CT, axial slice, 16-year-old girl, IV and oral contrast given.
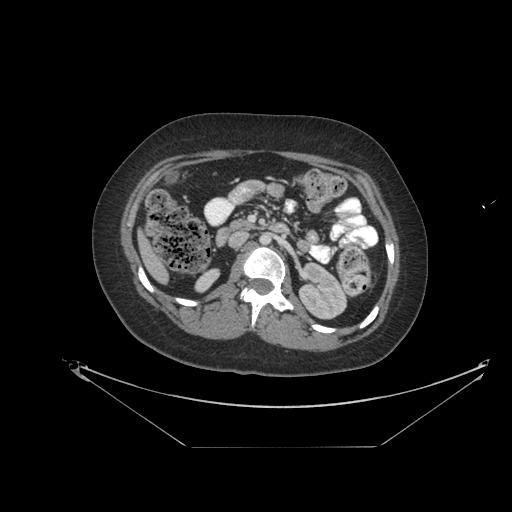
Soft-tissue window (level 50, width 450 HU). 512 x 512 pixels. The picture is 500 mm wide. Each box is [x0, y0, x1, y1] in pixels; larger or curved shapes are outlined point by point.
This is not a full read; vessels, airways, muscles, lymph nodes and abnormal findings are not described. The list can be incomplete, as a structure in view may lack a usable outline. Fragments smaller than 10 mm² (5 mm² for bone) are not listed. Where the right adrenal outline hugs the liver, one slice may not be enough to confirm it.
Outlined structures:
The liver is at outline 138,228 140,228 144,233 154,254 167,271 168,280 166,284 163,284 156,280 147,270 142,259 138,244. The large intestine is at outline 156,188 165,190 178,204 184,205 193,217 204,223 209,234 211,250 209,264 204,270 183,274 168,268 158,257 152,244 152,237 145,232 147,210 144,204 147,194; [297, 168, 347, 214]; [336, 244, 371, 296]. Gallbladder at [165, 171, 178, 183]. The right kidney is at outline 212,268 218,269 220,272 219,275 204,291 197,291 195,289 196,281 200,276. Small intestine: outline 250,179 257,179 265,184 270,182 280,183 284,187 283,194 281,197 273,197 265,192 258,193 245,202 236,205 223,223 214,226 210,225 204,215 205,205 215,197 226,198 232,189 241,182; [283, 198, 297, 213]; outline 310,229 314,229 316,231 319,238 317,242 318,244 324,244 337,248 329,262 326,264 323,264 318,261 308,252 302,252 296,246 296,243 301,239 303,240 305,238 306,233; [329, 196, 378, 249]. The duodenum is at outline 234,220 244,220 259,227 265,224 283,222 286,224 288,228 288,233 278,233 267,228 251,228 248,230 236,229 229,235 222,246 218,246 215,240 218,230 224,227 228,227 230,223. The spinal canal is at [252, 278, 272, 294]. Left kidney: [299, 262, 346, 319]. Bones: outline 140,268 142,269 152,287 152,291 150,291 140,280 138,275; [176, 298, 195, 306]; outline 259,247 265,247 271,250 278,255 283,262 285,273 280,284 280,290 281,294 293,307 291,309 280,310 268,302 261,307 256,320 252,324 252,303 244,300 242,291 244,289 253,289 258,294 265,295 274,288 270,280 264,277 252,278 244,272 244,264 252,252; [313, 324, 334, 333]; outline 376,306 378,310 375,317 366,325 360,327 360,324; [386, 244, 393, 262]. Skin surface: outline 206,112 300,114 330,118 362,130 377,141 391,158 423,221 427,239 427,282 413,324 384,358 360,369 308,377 266,377 211,371 158,353 124,326 106,298 94,267 92,222 98,199 112,174 144,139 169,122.